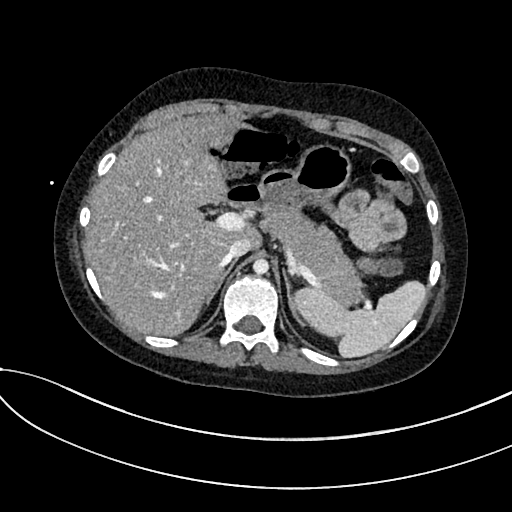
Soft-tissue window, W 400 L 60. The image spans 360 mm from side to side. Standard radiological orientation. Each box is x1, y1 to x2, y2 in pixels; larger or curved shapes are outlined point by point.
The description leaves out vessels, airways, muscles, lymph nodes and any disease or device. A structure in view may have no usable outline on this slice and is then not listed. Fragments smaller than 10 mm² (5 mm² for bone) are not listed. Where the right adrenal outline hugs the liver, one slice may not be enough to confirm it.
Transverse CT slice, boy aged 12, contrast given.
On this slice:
- Spinal canal: x1=238 y1=315 x2=261 y2=335
- Liver: outline [203, 114, 229, 118, 236, 128, 223, 146, 208, 148, 227, 186, 224, 199, 199, 205, 197, 210, 204, 222, 227, 231, 243, 228, 249, 222, 262, 236, 262, 242, 254, 250, 251, 249, 251, 241, 244, 236, 231, 243, 228, 248, 231, 259, 205, 294, 201, 311, 187, 330, 176, 336, 145, 333, 124, 325, 115, 316, 86, 258, 85, 240, 92, 216, 94, 191, 121, 151, 131, 142, 173, 120]
- Spleen: outline [410, 280, 418, 280, 425, 287, 425, 297, 419, 308, 386, 345, 360, 357, 343, 358, 337, 350, 340, 338, 321, 334, 309, 325, 299, 313, 293, 297, 297, 290, 310, 287, 324, 293, 346, 310, 373, 310, 380, 296, 393, 292]
- Stomach: outline [317, 145, 334, 146, 348, 157, 351, 169, 343, 189, 324, 205, 306, 205, 290, 211, 266, 210, 260, 186, 262, 175, 273, 168, 297, 169, 304, 153]
- Pancreas: outline [295, 211, 301, 211, 314, 222, 325, 225, 336, 235, 343, 252, 359, 276, 364, 291, 363, 301, 349, 308, 339, 304, 321, 289, 321, 282, 307, 266, 296, 260, 291, 249, 284, 248, 280, 239, 271, 237, 259, 226, 263, 212]
- Duodenum: x1=226 y1=183 x2=261 y2=211
- Small intestine: outline [375, 185, 384, 189, 395, 199, 396, 206, 405, 216, 407, 231, 401, 241, 402, 252, 399, 255, 374, 255, 363, 251, 352, 242, 348, 233, 321, 209, 336, 203, 343, 193, 357, 187, 364, 188, 375, 199, 377, 197]
- Large intestine: outline [242, 121, 299, 138, 303, 144, 300, 154, 248, 177, 226, 180, 217, 159, 209, 149, 224, 148]; x1=357 y1=256 x2=404 y2=277; x1=371 y1=158 x2=412 y2=204
- Right adrenal gland: outline [236, 258, 238, 259, 231, 268, 212, 300, 207, 305, 205, 302, 206, 296, 213, 285, 228, 269, 234, 259]
- Left adrenal gland: outline [282, 267, 285, 268, 285, 273, 292, 285, 290, 295, 295, 311, 298, 317, 306, 323, 305, 327, 298, 323, 289, 307]
- Bones: x1=80 y1=208 x2=90 y2=225; x1=86 y1=268 x2=101 y2=297; x1=98 y1=154 x2=115 y2=174; x1=146 y1=336 x2=176 y2=347; outline [245, 277, 252, 280, 258, 278, 264, 280, 275, 291, 277, 300, 272, 331, 277, 342, 276, 351, 272, 351, 263, 341, 256, 342, 249, 349, 239, 340, 229, 341, 224, 344, 220, 341, 227, 328, 224, 307, 226, 293, 230, 286] with a hole [247, 313, 256, 315, 266, 328, 262, 332, 251, 336, 234, 330, 231, 325]; outline [303, 349, 311, 350, 321, 354, 334, 360, 337, 363, 335, 365, 325, 365, 315, 362, 302, 351]; outline [412, 320, 416, 321, 414, 328, 403, 339, 391, 347, 390, 345, 399, 333]; x1=400 y1=152 x2=417 y2=171; x1=426 y1=201 x2=437 y2=223; x1=429 y1=261 x2=440 y2=284
- Skin surface: outline [204, 66, 242, 70, 286, 82, 333, 82, 367, 88, 399, 102, 423, 124, 451, 178, 467, 233, 467, 271, 457, 321, 443, 350, 423, 370, 384, 389, 321, 399, 292, 399, 241, 389, 188, 385, 120, 359, 78, 322, 60, 287, 54, 259, 54, 221, 62, 187, 89, 143, 134, 97, 165, 76]